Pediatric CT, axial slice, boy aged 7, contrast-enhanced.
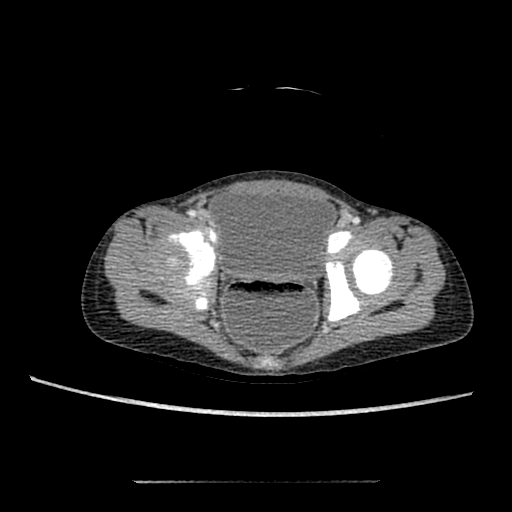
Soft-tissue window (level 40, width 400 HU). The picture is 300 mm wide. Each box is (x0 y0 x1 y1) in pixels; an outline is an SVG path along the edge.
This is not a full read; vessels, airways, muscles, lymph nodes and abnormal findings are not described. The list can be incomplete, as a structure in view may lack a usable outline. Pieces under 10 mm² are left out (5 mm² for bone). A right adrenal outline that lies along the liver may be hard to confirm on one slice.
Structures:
- Urinary bladder: outline M234 190L298 193L331 203L337 214L323 239L322 274L309 279H295L225 270L220 263L216 226L208 221V204L218 194Z
- Rectum: outline M240 277L281 278L306 284L313 291L318 305L317 323L313 330L291 347L276 353H261L236 343L224 326L221 302L226 285Z
- Left femoral head: (353 250 392 293)
- Other bones: outline M181 232H186L190 235L194 232L201 233L203 236V242L210 250L212 249L215 256L213 261V268L207 275L201 278L202 280L195 284H189L185 278L189 274L188 272L193 265L190 264L191 258L183 253L177 241V236Z; (196 297 207 309); (205 227 221 245); (267 358 276 367); (326 262 359 320); (328 232 351 253)
- Skin surface: outline M257 170H283L319 178L364 202L405 214L433 229L453 252L469 288L473 318L466 334L452 343L424 351L336 371L292 377L233 375L119 347L94 334L82 312V284L92 253L114 221L146 202L173 196L224 176Z